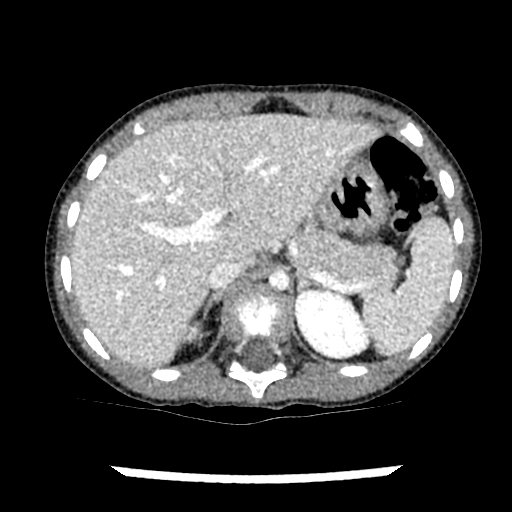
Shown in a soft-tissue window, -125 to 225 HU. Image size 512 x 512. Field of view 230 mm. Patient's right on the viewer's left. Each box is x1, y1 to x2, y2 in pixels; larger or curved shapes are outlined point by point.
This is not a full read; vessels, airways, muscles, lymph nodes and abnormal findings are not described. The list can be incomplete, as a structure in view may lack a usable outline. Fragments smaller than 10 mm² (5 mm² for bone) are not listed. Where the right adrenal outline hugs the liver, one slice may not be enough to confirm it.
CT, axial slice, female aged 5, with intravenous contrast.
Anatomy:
Vertebral canal: outline [259, 338, 264, 339, 269, 344, 273, 351, 274, 358, 273, 363, 268, 368, 262, 371, 254, 371, 248, 368, 244, 362, 243, 348, 245, 344, 250, 340]. The liver is at outline [244, 115, 344, 120, 375, 126, 379, 133, 326, 184, 289, 237, 268, 242, 249, 267, 238, 261, 222, 261, 210, 268, 203, 300, 184, 326, 175, 352, 167, 362, 157, 367, 143, 367, 124, 361, 90, 327, 76, 296, 72, 243, 84, 202, 112, 159, 146, 134, 175, 124]; area 86.4 cm². The spleen is at outline [432, 216, 444, 219, 452, 242, 452, 266, 443, 302, 431, 324, 415, 341, 394, 354, 382, 355, 375, 350, 368, 333, 363, 305, 389, 296, 412, 276, 411, 245, 422, 222]; area 13.2 cm². Stomach: outline [357, 156, 372, 168, 385, 191, 387, 214, 383, 224, 366, 235, 336, 234, 322, 227, 303, 228, 305, 218, 326, 187]; area 8.7 cm². Pancreas at outline [313, 228, 328, 232, 350, 244, 359, 246, 377, 243, 393, 248, 396, 254, 396, 276, 391, 291, 383, 297, 366, 301, 360, 293, 375, 287, 378, 284, 377, 277, 344, 283, 327, 270, 309, 271, 294, 266, 288, 256, 296, 257, 299, 254, 295, 236]; area 8.9 cm². Small bowel: x1=350 y1=234 x2=383 y2=243. Large bowel at outline [386, 134, 399, 139, 417, 153, 438, 187, 431, 213, 405, 236, 398, 236, 390, 229, 388, 194, 368, 159, 370, 143, 376, 137]; area 8.8 cm². Right adrenal at x1=202 y1=291 x2=222 y2=319. Left adrenal at x1=296 y1=272 x2=321 y2=292. Right kidney: x1=186 y1=320 x2=202 y2=343. The left kidney is at outline [321, 289, 344, 294, 351, 300, 369, 338, 367, 348, 361, 353, 345, 359, 326, 357, 313, 349, 303, 337, 295, 317, 296, 297, 308, 290]; area 8.0 cm². Bone at x1=60 y1=256 x2=72 y2=291; x1=67 y1=202 x2=80 y2=226; x1=83 y1=328 x2=109 y2=359; x1=87 y1=154 x2=105 y2=179; x1=134 y1=123 x2=143 y2=134; x1=153 y1=369 x2=179 y2=381; outline [234, 362, 237, 363, 245, 371, 251, 371, 254, 373, 269, 371, 274, 369, 278, 364, 282, 364, 285, 368, 284, 371, 286, 374, 284, 377, 270, 382, 263, 390, 261, 396, 255, 397, 252, 394, 251, 389, 245, 382, 233, 378, 229, 375, 231, 371, 230, 368]; outline [254, 300, 257, 305, 255, 308, 257, 310, 260, 307, 260, 304, 263, 300, 270, 305, 275, 304, 277, 311, 271, 319, 272, 323, 269, 326, 269, 334, 261, 334, 259, 332, 252, 334, 246, 332, 245, 325, 240, 319, 240, 312, 238, 308, 243, 307, 247, 302, 253, 303]; x1=340 y1=365 x2=366 y2=376; x1=400 y1=123 x2=422 y2=146; x1=410 y1=333 x2=431 y2=358; x1=439 y1=170 x2=454 y2=197; x1=449 y1=270 x2=462 y2=301; x1=453 y1=219 x2=463 y2=243. Body surface (skin): outline [214, 83, 333, 83, 375, 90, 398, 100, 422, 118, 459, 165, 473, 195, 481, 227, 481, 258, 475, 286, 461, 319, 444, 345, 392, 391, 345, 407, 267, 410, 155, 406, 127, 397, 111, 387, 87, 368, 64, 341, 50, 307, 44, 269, 48, 222, 64, 181, 92, 143, 138, 104, 171, 90].